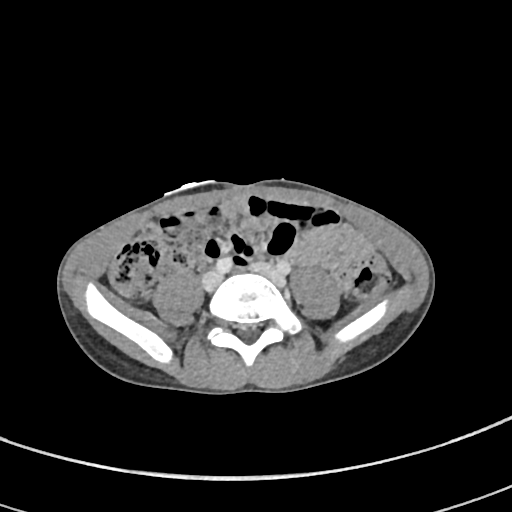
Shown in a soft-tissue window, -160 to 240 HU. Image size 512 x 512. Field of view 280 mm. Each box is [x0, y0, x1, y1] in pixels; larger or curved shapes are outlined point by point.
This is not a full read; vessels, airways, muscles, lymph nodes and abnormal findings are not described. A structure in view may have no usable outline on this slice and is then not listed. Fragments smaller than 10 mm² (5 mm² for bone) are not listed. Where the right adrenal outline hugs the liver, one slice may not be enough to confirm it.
Pediatric CT, axial slice, 8-year-old boy, with contrast.
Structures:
Small intestine: outline 241,194 332,208 343,216 343,222 349,222 372,243 387,267 373,263 362,265 347,276 342,288 320,265 295,266 283,258 265,254 257,255 245,268 237,268 231,257 224,256 207,270 199,272 197,260 188,249 174,245 154,232 140,230 144,223 156,217 204,208
Large intestine: outline 142,234 154,234 170,245 186,250 194,258 195,265 192,268 179,268 171,271 156,281 144,296 138,299 128,299 110,285 106,271 117,248 129,238; outline 369,265 379,266 386,269 392,277 391,287 381,295 372,299 364,301 354,301 349,299 346,295 346,283 348,278 357,269
Bones: outline 91,284 105,300 120,313 154,333 169,348 171,357 167,361 155,359 136,342 93,317 88,310 86,302 86,291; outline 239,274 256,274 268,280 300,324 299,329 294,332 285,329 281,339 265,345 250,364 247,364 235,349 215,345 209,338 210,332 219,328 244,344 251,345 265,331 279,326 273,318 239,322 222,318 211,311 210,303 220,285; outline 381,303 384,303 385,310 377,321 350,339 341,340 338,338 337,334 341,330
Skin surface: outline 206,180 240,185 265,180 291,180 336,194 392,220 419,241 431,261 435,284 425,316 411,336 374,367 296,391 230,392 221,395 192,393 137,385 111,375 80,348 64,320 56,287 62,259 77,240 95,228 171,190